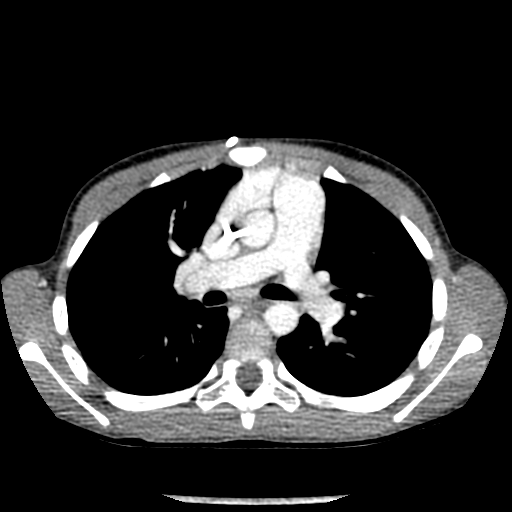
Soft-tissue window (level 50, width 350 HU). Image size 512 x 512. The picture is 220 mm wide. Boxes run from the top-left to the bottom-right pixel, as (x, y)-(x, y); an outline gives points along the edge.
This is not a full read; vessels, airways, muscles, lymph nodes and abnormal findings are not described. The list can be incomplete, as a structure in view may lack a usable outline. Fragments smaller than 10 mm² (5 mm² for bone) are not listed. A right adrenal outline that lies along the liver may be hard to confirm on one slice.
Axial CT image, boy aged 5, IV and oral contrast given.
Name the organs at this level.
Right lung, heart, spinal canal, esophagus and left lung.
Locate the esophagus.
At (241, 298)-(265, 316).
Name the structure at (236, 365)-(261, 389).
Spinal canal.
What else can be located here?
Right lung: outline (219, 166) (236, 168) (241, 174) (226, 190) (200, 242) (185, 248) (174, 239) (174, 208) (169, 214) (166, 243) (180, 259) (171, 285) (178, 296) (201, 303) (209, 292) (224, 295) (225, 299) (218, 305) (225, 309) (227, 318) (221, 352) (204, 376) (188, 387) (150, 394) (122, 391) (92, 369) (72, 335) (67, 304) (72, 269) (98, 227) (130, 200) (146, 190) (192, 172) (206, 172)
Heart: outline (268, 165) (279, 165) (305, 174) (317, 181) (323, 190) (323, 228) (315, 260) (307, 267) (290, 273) (241, 287) (220, 288) (208, 274) (202, 242) (227, 194) (240, 178)
Left lung: outline (325, 179) (356, 188) (391, 214) (422, 256) (431, 282) (429, 326) (414, 356) (391, 381) (360, 395) (337, 395) (310, 387) (288, 370) (277, 350) (278, 341) (292, 333) (305, 315) (317, 324) (325, 346) (345, 344) (347, 339) (335, 333) (334, 327) (346, 316) (357, 313) (345, 301) (333, 296) (338, 286) (330, 273) (316, 264) (326, 221) (326, 192) (322, 185)
Bones: outline (29, 341) (34, 342) (38, 346) (45, 359) (55, 372) (82, 400) (107, 418) (108, 423) (106, 425) (103, 425) (89, 410) (73, 398) (62, 387) (44, 365) (36, 361) (26, 360) (23, 358) (21, 355) (20, 348); (52, 297)-(67, 333); (62, 345)-(86, 383); (66, 222)-(96, 265); outline (193, 387) (196, 387) (196, 390) (188, 398) (187, 401) (160, 408) (137, 411) (126, 410) (114, 405) (107, 398) (106, 393) (120, 392) (137, 396) (158, 396) (182, 392); (152, 173)-(169, 185); outline (232, 359) (239, 362) (235, 368) (235, 383) (247, 398) (263, 381) (263, 370) (258, 364) (263, 359) (266, 359) (273, 367) (274, 377) (297, 395) (299, 400) (297, 407) (293, 411) (288, 411) (278, 403) (269, 401) (259, 407) (251, 408) (247, 404) (241, 408) (223, 401) (204, 411) (196, 403) (196, 394) (199, 390) (204, 390) (218, 381) (222, 377) (224, 363); (206, 368)-(215, 377); (229, 147)-(265, 165); (241, 413)-(254, 428); outline (280, 363) (295, 379) (313, 392) (313, 394) (319, 400) (317, 403) (310, 403) (306, 401) (306, 399) (298, 390) (296, 385) (287, 380) (282, 379) (278, 375) (277, 369); (324, 166)-(344, 181); outline (406, 376) (410, 376) (412, 379) (409, 385) (397, 398) (379, 410) (369, 412) (351, 412) (341, 409) (335, 405) (335, 401) (338, 398) (352, 398) (364, 396) (375, 392); outline (471, 333) (481, 340) (482, 346) (477, 351) (467, 353) (454, 362) (446, 374) (409, 411) (407, 415) (400, 421) (395, 421) (394, 416) (419, 395) (437, 377) (449, 363) (462, 340) (468, 334); (401, 216)-(432, 257); outline (439, 328) (441, 328) (443, 331) (440, 344) (431, 361) (426, 366) (422, 367) (420, 365) (419, 360) (420, 348) (429, 335); (433, 280)-(447, 319)
Skin surface: outline (256, 136) (319, 138) (348, 144) (392, 163) (425, 191) (455, 245) (494, 276) (507, 298) (507, 308) (493, 350) (470, 394) (453, 411) (427, 423) (386, 437) (347, 443) (156, 443) (105, 437) (64, 420) (47, 403) (24, 364) (1, 305) (1, 279) (17, 268) (42, 259) (53, 249) (76, 194) (109, 165) (165, 144)